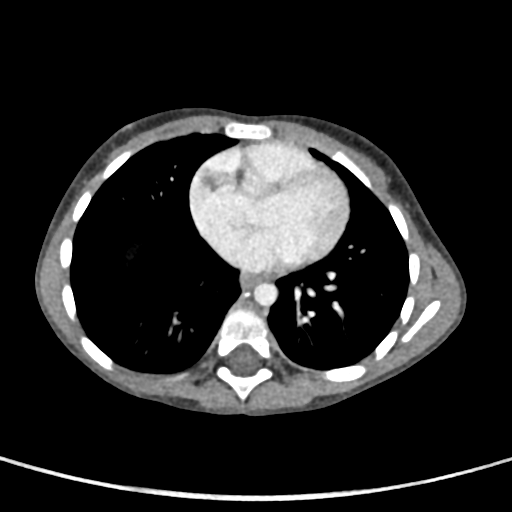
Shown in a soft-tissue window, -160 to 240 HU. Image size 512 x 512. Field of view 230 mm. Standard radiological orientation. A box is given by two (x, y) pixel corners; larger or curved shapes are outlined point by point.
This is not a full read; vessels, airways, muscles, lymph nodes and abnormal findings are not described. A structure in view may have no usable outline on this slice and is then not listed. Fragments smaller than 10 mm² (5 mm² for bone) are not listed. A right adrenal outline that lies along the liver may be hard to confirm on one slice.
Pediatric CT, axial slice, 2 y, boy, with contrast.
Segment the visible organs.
Right lung at outline (190, 134) (219, 134) (234, 141) (198, 166) (189, 183) (187, 197) (189, 213) (200, 237) (219, 258) (237, 271) (239, 294) (195, 362) (172, 372) (135, 370) (106, 354) (88, 336) (80, 321) (70, 278) (74, 234) (96, 192) (131, 157) (153, 144) with a hole (140, 235) (147, 239) (144, 252) (136, 264) (125, 269) (121, 265) (121, 252). The heart is at outline (275, 140) (298, 146) (339, 179) (347, 197) (348, 217) (337, 241) (315, 261) (286, 272) (246, 271) (224, 260) (200, 233) (190, 208) (190, 187) (200, 167) (220, 152) (242, 144). Spinal canal: (228, 345)-(260, 376). The esophagus is at (242, 273)-(269, 288). The left lung is at outline (316, 153) (350, 172) (379, 201) (389, 213) (407, 253) (405, 297) (383, 338) (356, 361) (327, 368) (305, 365) (290, 358) (268, 322) (270, 311) (281, 294) (277, 282) (327, 258) (338, 245) (350, 220) (352, 208) (348, 186) with a hole (329, 269) (337, 273) (335, 282) (338, 289) (335, 292) (322, 289) (329, 282) (324, 274) with a hole (301, 281) (317, 293) (315, 298) (305, 293) (302, 295) (302, 311) (313, 309) (316, 312) (312, 324) (305, 325) (303, 329) (295, 326) (292, 293) (293, 286) with a hole (333, 299) (337, 299) (344, 308) (343, 321) (329, 305). The bones are at (60, 240)-(71, 265); (62, 287)-(75, 316); (73, 194)-(89, 218); (82, 339)-(110, 367); (105, 153)-(128, 175); (218, 311)-(268, 356); outline (222, 368) (227, 369) (232, 375) (239, 378) (251, 377) (262, 369) (267, 370) (270, 374) (266, 379) (256, 384) (245, 396) (242, 397) (231, 385) (219, 375) (218, 372); (226, 124)-(269, 138); (327, 366)-(363, 381); outline (337, 153) (341, 153) (352, 162) (363, 173) (368, 182) (365, 183) (346, 166) (336, 160) (334, 156); (376, 333)-(396, 357); (390, 207)-(407, 236); (401, 298)-(413, 321); outline (433, 302) (437, 302) (439, 305) (435, 313) (410, 338) (405, 340) (404, 336) (417, 321) (424, 310); (410, 255)-(419, 281). The skin surface is at outline (180, 108) (310, 116) (348, 128) (380, 148) (405, 178) (462, 278) (465, 306) (452, 332) (430, 353) (393, 377) (331, 405) (293, 413) (252, 416) (191, 411) (128, 393) (91, 370) (60, 340) (38, 301) (36, 267) (44, 238) (70, 184) (110, 136) (136, 120).